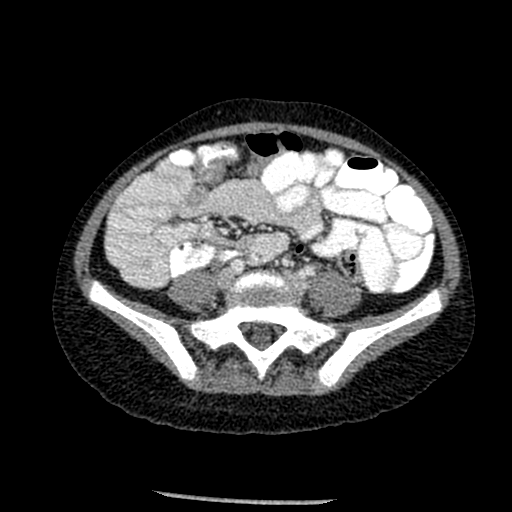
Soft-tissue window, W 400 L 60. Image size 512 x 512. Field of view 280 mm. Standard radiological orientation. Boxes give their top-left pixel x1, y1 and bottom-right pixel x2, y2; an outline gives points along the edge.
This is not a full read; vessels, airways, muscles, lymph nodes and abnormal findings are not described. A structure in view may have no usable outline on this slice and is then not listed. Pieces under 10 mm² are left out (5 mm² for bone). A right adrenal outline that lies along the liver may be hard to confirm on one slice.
Transverse CT slice, 8-year-old female, IV and oral contrast given.
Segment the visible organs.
| Label | Position |
|---|---|
| Small intestine | outline [272, 129, 291, 130, 371, 155, 389, 166, 418, 194, 433, 218, 435, 244, 429, 265, 414, 288, 396, 294, 375, 293, 366, 287, 360, 259, 353, 249, 345, 248, 330, 257, 321, 258, 300, 239, 279, 230, 220, 241, 204, 235, 179, 241, 167, 252, 170, 281, 162, 289, 142, 289, 123, 279, 119, 270, 106, 258, 103, 238, 106, 214, 120, 192, 142, 174, 161, 165, 182, 166, 198, 183, 217, 186, 226, 179, 241, 156, 241, 136, 247, 132] |
| Large intestine | outline [220, 139, 231, 140, 238, 151, 238, 156, 226, 171, 223, 178, 217, 183, 204, 183, 198, 180, 186, 166, 176, 162, 170, 163, 168, 161, 175, 155, 177, 150, 198, 146]; x1=169 y1=238 x2=236 y2=276; x1=330 y1=251 x2=362 y2=282 |
| Bones | outline [94, 282, 97, 282, 123, 305, 148, 317, 161, 320, 172, 327, 177, 333, 179, 342, 196, 368, 194, 376, 191, 379, 182, 377, 167, 352, 156, 339, 142, 327, 118, 312, 91, 299, 90, 292]; outline [237, 306, 250, 308, 291, 306, 297, 308, 306, 318, 331, 327, 335, 334, 308, 352, 292, 344, 286, 346, 268, 365, 260, 378, 258, 369, 236, 343, 228, 341, 213, 348, 192, 332, 193, 324, 219, 318] with a hole [256, 320, 281, 324, 286, 331, 268, 348, 260, 351, 244, 339, 237, 327, 242, 321]; outline [256, 273, 266, 275, 273, 279, 282, 280, 283, 284, 278, 286, 275, 282, 272, 284, 265, 280, 261, 285, 258, 283, 254, 283, 250, 286, 241, 283, 241, 280, 243, 278, 250, 275, 254, 275]; outline [434, 290, 439, 295, 438, 298, 441, 305, 437, 311, 386, 332, 375, 339, 354, 357, 333, 384, 328, 386, 320, 380, 319, 371, 343, 345, 351, 332, 363, 328, 380, 326, 401, 317] |
| Skin surface | outline [236, 98, 314, 102, 346, 112, 411, 160, 438, 189, 455, 216, 469, 261, 474, 302, 473, 334, 460, 361, 406, 404, 366, 421, 297, 433, 185, 431, 151, 423, 122, 411, 86, 383, 65, 356, 54, 328, 52, 299, 62, 248, 78, 212, 104, 178, 144, 143, 201, 108] |